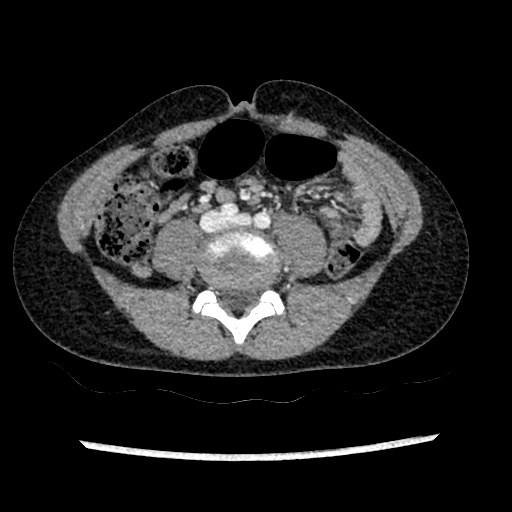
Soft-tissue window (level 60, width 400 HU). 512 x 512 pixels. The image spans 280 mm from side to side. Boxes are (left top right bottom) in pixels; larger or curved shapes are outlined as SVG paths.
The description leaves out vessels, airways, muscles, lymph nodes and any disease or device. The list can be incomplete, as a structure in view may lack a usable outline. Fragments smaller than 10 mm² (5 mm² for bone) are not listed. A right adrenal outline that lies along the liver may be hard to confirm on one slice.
CT, axial slice, 9 y, boy, contrast-enhanced.
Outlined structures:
The small intestine is at (159 178 188 206); outline M203 179L215 182L223 188L231 191L235 194V199L229 202L218 201L211 192L200 189L199 185Z; (237 174 264 192); outline M342 150L359 163L379 198L382 211L381 228L376 240L367 248L361 247L351 238L329 237L317 216L318 209L323 205L348 218L356 212V200L338 167L339 154Z. The large intestine is at outline M233 116L257 122L268 138L278 132H289L331 142L338 149L336 168L305 181L290 182L271 175L262 156L248 171L225 181L206 177L198 165L194 167L192 177L162 178L157 186L160 207L147 261L130 267L104 257L96 247L94 218L102 193L114 177L139 170L147 163L150 154L160 148L177 144L196 148L209 129Z; (325 239 363 280). The bones are at outline M206 290L214 294L216 297V303L230 317L236 319L246 317L260 302L262 294L268 290L275 292L279 296L283 305V310L280 314L274 313L259 319L251 327L243 341L237 343L234 340L233 334L218 319L202 315L200 310L198 312L194 311L193 305L196 298L200 293Z; (210 241 227 254); outline M235 234H238L240 236H247L250 234L252 236L261 238L270 246L272 253H267L263 257L257 258L238 243H229L227 241L229 240L232 242L236 237Z. The skin surface is at outline M276 80L304 82L335 95L414 155L442 183L459 213L468 247L465 286L445 325L423 345L388 361L360 367L248 377L192 375L112 366L74 355L46 337L26 313L13 273L16 233L26 208L41 186L69 161L139 110L170 92L189 86H213L235 99H244L262 85Z.